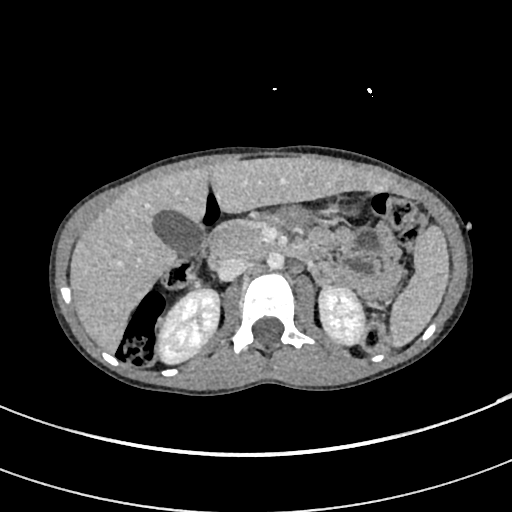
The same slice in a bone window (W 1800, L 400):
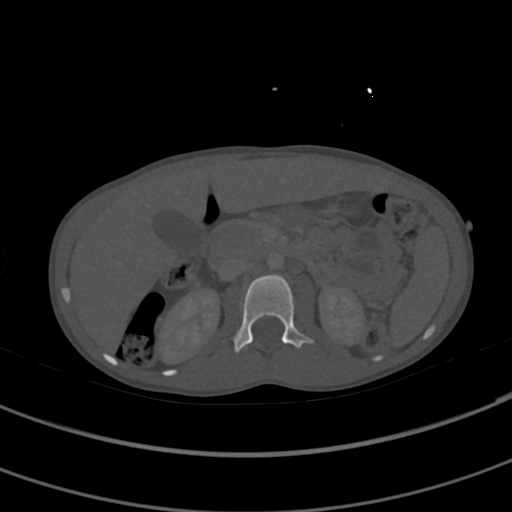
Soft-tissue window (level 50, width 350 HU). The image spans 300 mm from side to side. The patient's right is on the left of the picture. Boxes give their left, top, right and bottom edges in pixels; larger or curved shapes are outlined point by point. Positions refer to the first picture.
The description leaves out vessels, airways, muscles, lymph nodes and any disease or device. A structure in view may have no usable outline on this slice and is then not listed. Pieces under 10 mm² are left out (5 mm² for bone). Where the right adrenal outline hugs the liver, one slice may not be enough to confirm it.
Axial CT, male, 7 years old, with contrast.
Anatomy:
| Structure | Location |
|---|---|
| Liver | outline (280, 158) (324, 160) (367, 170) (392, 180) (415, 197) (378, 190) (351, 190) (226, 212) (220, 208) (208, 181) (205, 208) (200, 219) (167, 205) (156, 208) (150, 215) (149, 227) (153, 236) (176, 257) (132, 307) (114, 351) (107, 353) (99, 347) (78, 316) (72, 291) (71, 265) (78, 240) (100, 213) (132, 188) (160, 176) (207, 165); 65.9 cm² |
| Large intestine | outline (179, 259) (190, 259) (195, 262) (195, 266) (191, 270) (195, 277) (189, 285) (181, 289) (165, 290) (167, 306) (157, 325) (154, 364) (140, 368) (120, 362) (114, 354) (130, 314) (164, 272); outline (209, 187) (211, 188) (214, 198) (221, 212) (220, 219) (212, 227) (207, 227) (202, 222) (206, 212); left=361, top=319, right=390, bottom=353; outline (379, 192) (388, 193) (410, 201) (427, 217) (427, 224) (418, 237) (411, 253) (398, 243) (396, 233) (390, 224) (384, 218) (374, 214) (371, 210) (369, 200) (372, 195); 22.9 cm² |
| Gallbladder | left=150, top=207, right=206, bottom=254; 6.7 cm² |
| Right kidney | outline (198, 289) (214, 290) (219, 297) (219, 316) (215, 331) (207, 342) (187, 359) (177, 363) (165, 363) (161, 360) (158, 351) (162, 324) (176, 303) (190, 292); 11.3 cm² |
| Duodenum | outline (213, 248) (231, 252) (235, 254) (235, 256) (227, 259) (216, 270) (213, 270) (210, 268) (208, 262) (210, 250); left=277, top=245, right=310, bottom=260; 2.5 cm² |
| Pancreas | left=209, top=219, right=275, bottom=258; 6.6 cm² |
| Spinal canal | left=254, top=317, right=281, bottom=342 |
| Stomach | left=275, top=205, right=312, bottom=222; left=343, top=204, right=360, bottom=215; 2.4 cm² |
| Small intestine | outline (380, 220) (388, 225) (401, 250) (398, 263) (403, 270) (393, 293) (384, 300) (367, 300) (353, 288) (319, 285) (311, 273) (314, 265) (310, 259) (312, 252) (305, 244) (310, 231) (315, 226) (331, 231) (337, 226) (352, 230) (374, 228); 19.7 cm² |
| Left kidney | left=318, top=287, right=365, bottom=345; 7.5 cm² |
| Spleen | outline (432, 225) (441, 230) (445, 240) (448, 258) (446, 286) (425, 326) (408, 342) (395, 347) (392, 345) (393, 338) (390, 330) (392, 308) (396, 298) (415, 274) (414, 258) (418, 242) (425, 230); 13.9 cm² |
| Bones | left=61, top=288, right=70, bottom=302; left=102, top=353, right=117, bottom=365; left=162, top=369, right=176, bottom=376; outline (268, 274) (280, 275) (287, 282) (293, 298) (293, 324) (301, 334) (312, 339) (313, 343) (303, 343) (298, 348) (290, 343) (285, 344) (281, 340) (284, 332) (283, 323) (276, 316) (265, 314) (251, 325) (252, 341) (236, 352) (233, 338) (242, 324) (243, 303) (248, 286) (256, 278); left=375, top=356, right=381, bottom=359; left=423, top=325, right=434, bottom=339 |
| Skin surface | outline (296, 145) (338, 148) (385, 162) (433, 187) (465, 221) (473, 260) (469, 295) (453, 327) (430, 351) (388, 375) (342, 389) (312, 391) (264, 384) (231, 393) (200, 396) (153, 391) (127, 384) (95, 366) (73, 345) (52, 305) (49, 259) (59, 225) (79, 201) (109, 182) (170, 156) (230, 146) (269, 148) |